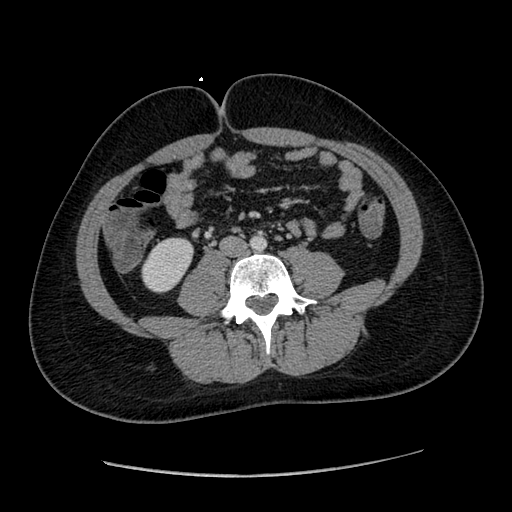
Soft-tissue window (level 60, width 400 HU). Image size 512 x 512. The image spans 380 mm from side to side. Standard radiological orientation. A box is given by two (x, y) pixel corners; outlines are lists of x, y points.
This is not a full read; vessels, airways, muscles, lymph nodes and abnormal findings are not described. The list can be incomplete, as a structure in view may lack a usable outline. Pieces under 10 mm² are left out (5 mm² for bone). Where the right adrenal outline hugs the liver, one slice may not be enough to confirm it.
CT, axial slice, 16 y, boy, IV contrast given.
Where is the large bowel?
Outline (146, 166) (161, 167) (166, 170) (166, 189) (161, 204) (151, 215) (149, 238) (141, 260) (128, 273) (121, 274) (112, 261) (110, 249) (102, 232) (102, 223) (118, 192); outline (366, 196) (380, 196) (385, 203) (383, 210) (381, 233) (373, 239) (363, 234) (360, 228) (357, 215) (358, 206) (361, 200).
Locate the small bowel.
Outline (216, 145) (222, 147) (232, 156) (244, 150) (257, 154) (250, 163) (255, 172) (248, 176) (238, 176) (228, 170) (223, 160) (211, 162) (208, 158) (202, 161) (191, 172) (198, 184) (193, 189) (193, 202) (190, 208) (193, 212) (199, 214) (200, 217) (194, 223) (178, 227) (164, 204) (164, 196) (170, 176) (178, 172) (182, 168) (183, 163) (192, 156) (211, 149); outline (309, 146) (315, 147) (316, 152) (307, 158) (296, 162) (291, 162) (284, 158) (284, 156) (290, 152); outline (297, 218) (310, 219) (315, 224) (316, 234) (313, 237) (309, 237) (306, 235) (301, 235) (297, 237) (294, 236) (286, 225); outline (323, 151) (328, 151) (334, 155) (336, 159) (334, 164) (324, 166) (320, 163) (318, 156); outline (341, 160) (349, 160) (361, 170) (363, 175) (364, 191) (353, 208) (345, 232) (337, 237) (323, 238) (322, 235) (326, 231) (334, 225) (340, 224) (342, 222) (348, 205) (349, 194) (346, 191) (341, 190) (338, 182) (338, 178) (341, 174) (341, 171) (338, 167) (338, 162).
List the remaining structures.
- Right kidney: outline (168, 238) (179, 238) (187, 241) (192, 247) (192, 254) (179, 279) (168, 289) (164, 291) (155, 291) (145, 282) (143, 269) (152, 250) (159, 243)
- Bone: outline (255, 254) (277, 258) (285, 268) (295, 292) (315, 302) (308, 303) (303, 311) (301, 308) (299, 311) (293, 307) (290, 314) (279, 313) (275, 317) (270, 330) (268, 352) (261, 330) (250, 317) (237, 323) (234, 315) (227, 317) (222, 312) (230, 299) (230, 278) (235, 265) (240, 260) with a hole (270, 291) (279, 299) (268, 314) (258, 315) (245, 305) (244, 302) (248, 296) (256, 294) (262, 296)
- Body surface (skin): outline (257, 74) (297, 76) (336, 91) (365, 111) (436, 176) (463, 219) (481, 267) (483, 303) (470, 343) (462, 355) (432, 381) (405, 393) (378, 399) (276, 403) (172, 423) (125, 423) (76, 407) (57, 393) (41, 373) (34, 359) (28, 328) (30, 296) (38, 261) (64, 196) (100, 135) (136, 101) (177, 86) (193, 86) (219, 98) (237, 81)